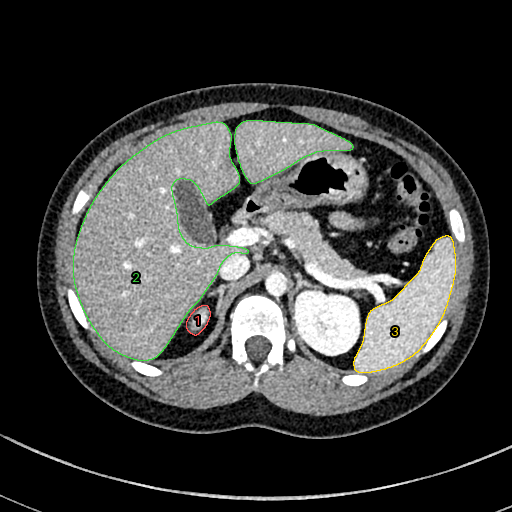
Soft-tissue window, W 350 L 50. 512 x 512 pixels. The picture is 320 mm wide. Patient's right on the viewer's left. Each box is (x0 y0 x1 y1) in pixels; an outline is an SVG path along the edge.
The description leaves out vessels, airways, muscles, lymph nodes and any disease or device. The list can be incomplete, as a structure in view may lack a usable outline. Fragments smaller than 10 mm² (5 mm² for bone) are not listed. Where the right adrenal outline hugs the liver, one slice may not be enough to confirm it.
CT, axial slice, 10 y, girl, with contrast.
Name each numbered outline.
1: right kidney
2: liver
3: spleen
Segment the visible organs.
- Vertebral canal: outline M255 335L265 336L268 338L270 342V350L267 355L261 360L251 359L246 352V340Z
- Liver: outline M216 121L224 123L231 134L229 156L238 172L239 183L208 205L191 180L177 179L171 189L178 228L192 246L229 245L245 248L248 252L232 253L222 262L200 299L156 357L148 360L127 357L101 339L80 303L73 278V255L81 225L99 191L133 155L166 134Z; outline M246 120L314 124L344 138L353 147L350 150L317 151L261 181L250 183L240 167L234 144L235 129Z
- Gallbladder: outline M182 180L188 181L195 187L205 205L215 226L217 235L215 243L210 245L193 244L187 240L182 232L178 204L174 193L176 184Z
- Spleen: outline M445 235L453 241L455 274L438 325L421 348L404 361L376 371H356L353 361L363 340L368 313L391 300L404 287L420 269L435 240Z
- Stomach: outline M332 152L352 156L364 166L368 176V189L359 201L337 206L272 209L253 194L259 185L289 171L310 156Z
- Pancreas: outline M288 210H302L309 213L319 225L326 242L334 250L352 265L370 273L350 279L330 275L305 260L294 240L289 237L278 236L261 222L269 213Z
- Duodenum: outline M250 194L260 203L269 208L271 211L258 213L251 216L242 223L237 225L233 224L230 221L231 216L236 210L242 206L246 197Z
- Small bowel: outline M333 210H345L361 218L378 216L381 221L377 226L371 229L356 232L345 231L333 227L328 223L326 218L327 215Z
- Large bowel: outline M397 160H403L407 163L423 187L429 191L433 203L431 222L427 231L417 241L411 251L400 255L393 254L387 248L386 241L398 225H406L416 217V214L412 209L401 204L395 198L397 183L388 175L387 169Z
- Right adrenal: outline M221 284H225V289L219 311L215 316V308L219 295L217 294L211 297H206V295L212 289Z
- Left adrenal: outline M296 272H300L306 281L320 285L325 288L316 289L310 287H302L293 295L296 286V279L293 274Z
- Right kidney: outline M201 305L208 306L210 316L205 327L198 334L194 335L187 330L186 321L194 309Z
- Left kidney: outline M307 289L342 294L351 298L359 306L360 332L356 342L348 351L333 356L324 355L309 346L298 333L294 313L295 298L298 293Z
- Bone: outline M69 290H71L74 293L78 300L87 323L86 327L78 321L70 307L68 298Z; (73 191 89 212); outline M133 362H141L153 366L158 369L161 373L155 376H148L136 370L132 365Z; outline M250 296L267 298L281 311L285 339L282 346V362L280 364L277 362L272 364L267 360L272 343L266 336L261 334L251 335L245 340L244 348L247 357L244 361L239 363L232 356V315L237 305L243 299Z; (257 364 268 374); (288 340 294 349); (342 374 366 386); outline M444 320L446 322V325L440 338L432 347L427 351H424L428 339L434 330Z; outline M452 210H455L461 219L464 232V238L462 241H460L456 237L452 230L450 223V212Z
- Body surface (skin): outline M248 82L332 90L369 100L401 114L447 152L469 180L481 205L489 242V287L485 313L475 341L454 375L431 398L413 411L379 427L343 437L310 439L258 427L187 433L150 425L116 410L86 388L63 361L46 329L36 282L38 240L48 202L71 162L97 135L141 106L197 88Z